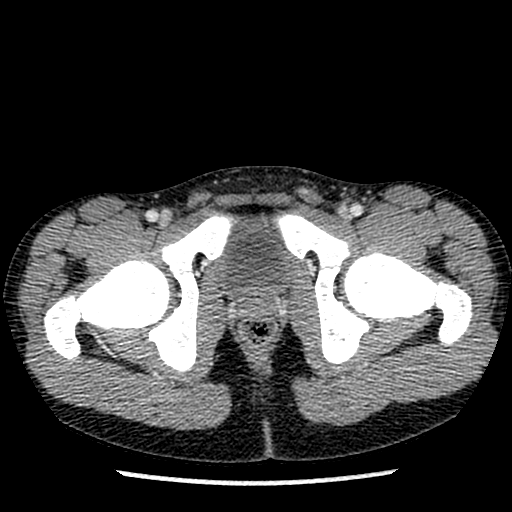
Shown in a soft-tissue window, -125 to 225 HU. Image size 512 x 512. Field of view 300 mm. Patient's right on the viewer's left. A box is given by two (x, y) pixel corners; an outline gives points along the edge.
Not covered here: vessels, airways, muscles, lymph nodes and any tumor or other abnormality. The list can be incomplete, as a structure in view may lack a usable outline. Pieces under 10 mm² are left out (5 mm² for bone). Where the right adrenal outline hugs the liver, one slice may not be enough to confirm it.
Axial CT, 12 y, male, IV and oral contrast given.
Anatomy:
Right proximal femur: outline (133, 260) (151, 264) (167, 282) (168, 301) (160, 317) (148, 325) (133, 328) (106, 328) (79, 319) (74, 325) (74, 336) (80, 352) (69, 359) (58, 353) (46, 335) (44, 317) (47, 311) (60, 300) (80, 295) (119, 264). Urinary bladder at outline (250, 229) (266, 231) (282, 245) (290, 261) (289, 283) (279, 293) (228, 297) (223, 293) (219, 282) (222, 255) (228, 242) (236, 233). Prostate at (236, 298)-(277, 316). Rectum: (237, 318)-(277, 364). Left proximal femur: outline (369, 255) (389, 256) (435, 284) (450, 284) (465, 292) (471, 302) (471, 312) (461, 335) (450, 344) (441, 342) (438, 331) (444, 311) (436, 305) (406, 316) (374, 318) (361, 313) (347, 297) (345, 279) (350, 267). The other bones are at outline (215, 216) (227, 221) (227, 234) (217, 257) (209, 259) (199, 251) (191, 260) (191, 272) (198, 291) (196, 356) (193, 364) (181, 371) (174, 369) (160, 357) (156, 344) (149, 338) (149, 332) (173, 313) (182, 297) (180, 284) (163, 259) (162, 250); outline (286, 216) (299, 216) (347, 245) (348, 254) (342, 260) (333, 280) (333, 295) (348, 311) (364, 320) (368, 328) (360, 337) (353, 355) (340, 363) (329, 361) (322, 351) (315, 291) (322, 268) (319, 257) (311, 249) (302, 257) (292, 253) (286, 244) (280, 223). The outer skin contour is at outline (268, 165) (303, 168) (351, 182) (406, 180) (432, 184) (464, 197) (491, 222) (510, 252) (510, 298) (487, 364) (459, 410) (435, 431) (397, 447) (354, 459) (309, 465) (276, 462) (241, 467) (189, 465) (115, 449) (66, 426) (30, 376) (1, 296) (1, 285) (10, 260) (24, 234) (48, 211) (82, 196) (104, 192) (149, 192) (213, 170).